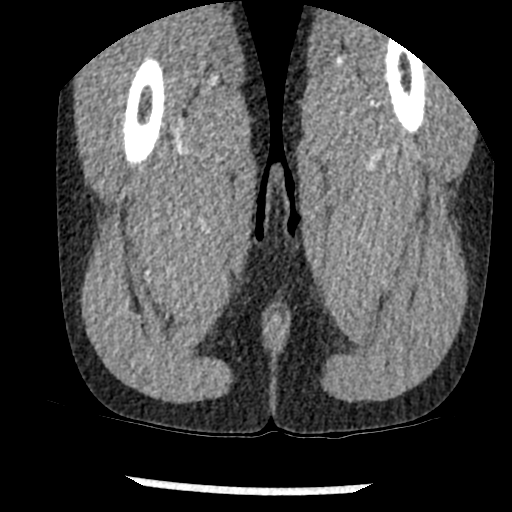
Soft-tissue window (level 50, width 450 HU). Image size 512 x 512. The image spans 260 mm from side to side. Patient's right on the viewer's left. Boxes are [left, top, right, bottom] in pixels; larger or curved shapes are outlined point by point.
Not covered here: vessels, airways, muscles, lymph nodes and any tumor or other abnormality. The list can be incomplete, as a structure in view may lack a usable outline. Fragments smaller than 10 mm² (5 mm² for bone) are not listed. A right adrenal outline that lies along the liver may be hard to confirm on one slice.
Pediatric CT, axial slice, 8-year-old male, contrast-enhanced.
Structures:
| Structure | Location |
|---|---|
| Gonad (testis) | [273, 164, 282, 182] |
| Skeleton | outline 146,58 156,61 161,69 164,107 158,137 151,151 145,159 134,163 126,157 122,130 129,89 136,72; outline 388,41 397,43 411,53 418,59 424,71 425,99 423,118 421,124 411,132 402,125 393,110 388,82 385,77 385,58 |
| Outer skin contour | outline 212,1 239,1 249,24 267,91 275,105 282,92 298,24 306,12 315,9 349,18 404,47 450,90 476,127 493,168 491,236 483,303 475,341 461,377 448,396 425,415 395,427 358,433 301,435 269,427 241,435 204,436 155,428 126,419 105,407 85,383 68,340 60,286 56,214 56,133 60,97 69,82 90,61 117,41 162,18 |